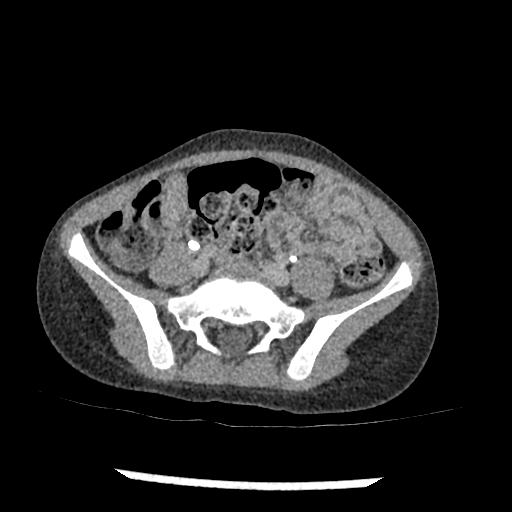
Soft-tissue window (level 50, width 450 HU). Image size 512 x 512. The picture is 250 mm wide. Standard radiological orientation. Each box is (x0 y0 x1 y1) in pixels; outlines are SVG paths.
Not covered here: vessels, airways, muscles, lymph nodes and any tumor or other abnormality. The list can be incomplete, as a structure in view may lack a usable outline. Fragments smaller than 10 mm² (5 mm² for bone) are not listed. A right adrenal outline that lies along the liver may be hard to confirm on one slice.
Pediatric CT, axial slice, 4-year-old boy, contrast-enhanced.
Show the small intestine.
Outline M171 171H178L183 175V196L187 213L182 226L183 241L170 242L163 246L159 243L155 232L144 223H136L123 228V203L144 183Z; outline M319 175L344 185L362 201L375 226L380 250L354 249L340 263H330L312 256L277 253L268 247L263 232L266 214L305 209L315 191Z.
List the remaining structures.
- Large intestine: outline M118 208L123 210L122 230L135 225H144L153 232L158 243V251L154 259L145 268L135 273L123 271L112 265L102 252L96 237V228L103 217Z; outline M250 156L312 172L316 176L314 188L302 209L267 211L264 214L261 239L255 250L230 262L215 261L217 251L213 246L197 239L188 240L184 235L189 213L185 197L186 173L196 166Z; outline M356 251H377L381 253L384 260L385 272L383 277L378 282L360 288L350 287L342 283L340 280V268L342 263L349 254Z
- Bones: outline M78 233L82 237L89 255L96 265L115 284L127 292L142 297L152 303L159 325L171 347L173 355V363L168 368L161 369L152 364L148 354L145 334L131 304L106 279L69 254L68 250L71 240Z; outline M222 277L237 282L254 281L263 285L287 306L301 310L303 319L294 325L287 336L273 338L265 351L249 352L270 330L264 321L238 324L206 316L199 324L207 341L218 353L204 348L197 342L194 331L180 326L175 315L168 309V300L189 295L205 283Z; outline M403 262L408 265L410 270L412 277L411 284L360 308L345 318L329 335L319 350L310 372L302 379L292 378L287 372L290 362L310 335L316 322L326 315L338 314L350 310L373 297L389 282Z
- Skin surface: outline M223 129L289 133L317 142L387 194L420 231L435 274L437 327L431 350L419 374L393 399L362 411L327 415H300L229 403L187 401L100 383L73 368L52 345L38 309L37 274L44 245L58 219L75 202L96 189L193 138Z